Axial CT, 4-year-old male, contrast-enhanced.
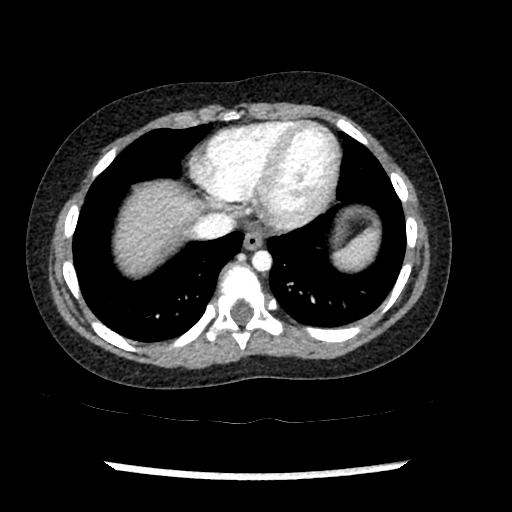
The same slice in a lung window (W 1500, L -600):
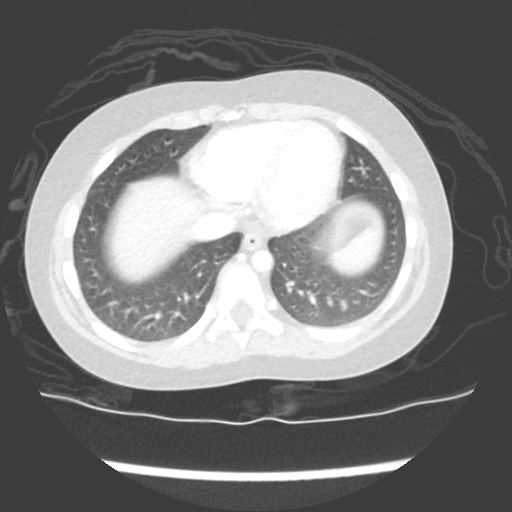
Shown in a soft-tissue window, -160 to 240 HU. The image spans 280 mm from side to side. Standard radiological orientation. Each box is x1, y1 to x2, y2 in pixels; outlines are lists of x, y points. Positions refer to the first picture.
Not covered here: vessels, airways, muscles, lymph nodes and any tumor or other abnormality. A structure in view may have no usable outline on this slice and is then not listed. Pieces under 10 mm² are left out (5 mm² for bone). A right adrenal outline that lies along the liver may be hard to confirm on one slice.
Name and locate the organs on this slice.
Spinal canal: outline [237, 302, 245, 302, 252, 309, 251, 316, 245, 323, 238, 323, 231, 316, 231, 309]
Right lung: outline [203, 124, 209, 125, 210, 129, 179, 160, 178, 175, 158, 175, 127, 186, 107, 228, 105, 241, 109, 264, 123, 280, 141, 282, 162, 270, 195, 242, 217, 240, 238, 232, 242, 235, 241, 243, 237, 252, 222, 265, 201, 316, 188, 329, 157, 341, 134, 339, 108, 326, 90, 308, 82, 294, 72, 247, 80, 212, 94, 181, 135, 140, 160, 128, 184, 130]
Left lung: outline [343, 134, 364, 146, 389, 179, 403, 213, 405, 250, 395, 280, 374, 309, 338, 325, 312, 325, 294, 318, 276, 298, 270, 286, 274, 258, 268, 241, 327, 218, 311, 247, 323, 254, 326, 264, 345, 276, 358, 276, 369, 270, 378, 260, 384, 242, 384, 222, 380, 212, 365, 201, 343, 200, 338, 194, 345, 149] with a hole [308, 291, 315, 295, 315, 305, 309, 301]
Heart: outline [266, 120, 312, 120, 329, 130, 341, 149, 332, 203, 325, 211, 293, 229, 273, 229, 222, 207, 202, 190, 188, 170, 193, 150, 213, 132, 234, 124]
Esophagus: x1=244 y1=233 x2=262 y2=249
Liver: outline [162, 179, 179, 182, 197, 191, 227, 212, 236, 225, 215, 238, 188, 239, 149, 272, 132, 277, 121, 270, 114, 256, 113, 239, 118, 218, 137, 185]
Spleen: outline [375, 220, 379, 220, 380, 222, 381, 235, 379, 247, 373, 261, 365, 268, 355, 272, 345, 272, 338, 269, 331, 260, 331, 254, 345, 246]
Stomach: outline [338, 218, 345, 219, 349, 225, 349, 229, 344, 243, 340, 247, 334, 249, 331, 245, 331, 237, 335, 222]
Bones: outline [65, 262, 69, 262, 75, 272, 78, 286, 77, 297, 73, 294, 64, 278, 62, 269]; x1=64 y1=206 x2=78 y2=236; x1=93 y1=150 x2=114 y2=175; outline [95, 322, 101, 324, 119, 335, 134, 350, 126, 350, 106, 341, 95, 331, 93, 327, 93, 324]; outline [209, 305, 213, 306, 215, 314, 203, 327, 199, 334, 190, 342, 182, 346, 175, 346, 175, 342, 199, 321]; outline [236, 266, 247, 268, 255, 276, 259, 284, 259, 290, 263, 295, 264, 309, 281, 324, 281, 331, 278, 334, 270, 333, 261, 327, 247, 329, 246, 326, 254, 314, 254, 309, 248, 301, 243, 297, 239, 297, 231, 305, 229, 311, 237, 329, 218, 329, 214, 333, 213, 340, 207, 337, 206, 334, 211, 330, 219, 315, 218, 300, 224, 294, 222, 284, 228, 272]; x1=225 y1=112 x2=238 y2=119; x1=233 y1=332 x2=249 y2=349; x1=268 y1=300 x2=275 y2=309; outline [356, 327, 359, 330, 353, 336, 340, 342, 327, 342, 317, 339, 312, 336, 307, 329, 314, 328, 336, 330]; x1=337 y1=119 x2=366 y2=143; outline [407, 264, 410, 267, 408, 278, 394, 302, 384, 311, 383, 310, 391, 297, 400, 272, 402, 268]; x1=391 y1=173 x2=408 y2=201; x1=406 y1=218 x2=417 y2=246
Skin surface: outline [290, 71, 335, 74, 371, 88, 398, 110, 429, 155, 443, 190, 451, 230, 447, 285, 429, 329, 409, 350, 388, 363, 356, 375, 329, 379, 255, 378, 205, 387, 153, 389, 117, 383, 80, 365, 60, 346, 45, 324, 32, 295, 26, 267, 30, 210, 44, 172, 61, 144, 97, 110, 142, 90, 184, 82, 227, 82]